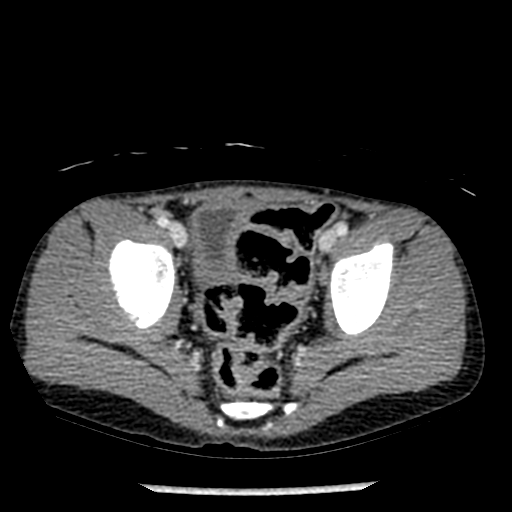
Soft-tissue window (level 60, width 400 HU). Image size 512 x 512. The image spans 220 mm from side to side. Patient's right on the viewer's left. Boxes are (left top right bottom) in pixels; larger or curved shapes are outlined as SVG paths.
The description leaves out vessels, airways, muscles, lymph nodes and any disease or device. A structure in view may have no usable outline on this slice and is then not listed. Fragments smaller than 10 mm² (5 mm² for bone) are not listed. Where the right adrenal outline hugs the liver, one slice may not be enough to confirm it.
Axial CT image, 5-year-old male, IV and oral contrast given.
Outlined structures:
- Large intestine: outline M326 199L338 203L340 210L315 239L314 288L307 302L305 319L278 351L263 354L242 370L239 395L230 399L219 390L214 377L216 343L190 311L194 296L200 290L225 285L232 279L236 269L238 234L255 213Z
- Urinary bladder: outline M227 201L246 202L250 207V212L235 233L233 266L229 278L215 286H208L202 284L196 274L193 217L195 211L205 205Z
- Rectum: outline M263 360L274 361L280 367L282 380L279 392L277 395L270 398H247L242 394V377L248 368Z
- Skeleton: outline M123 240L153 244L166 250L171 256L174 281L169 302L163 314L144 328L138 327L136 321L131 319L130 314L120 305L121 295L112 258L116 245Z; (216 419 223 427); outline M235 402L263 403L270 405L271 408L255 417L238 418L227 414L221 408L223 404H230Z; (285 404 293 412); outline M383 243L392 246L390 281L383 307L371 325L357 334H348L340 327L332 305L330 286L332 271L341 259L368 252L375 245Z
- Outer skin contour: outline M222 179L296 183L392 200L410 205L434 220L459 252L479 309L484 359L479 377L470 391L449 406L369 435L322 447L273 452L226 446L171 445L104 427L53 406L32 379L12 327L20 282L41 237L70 209L96 196Z